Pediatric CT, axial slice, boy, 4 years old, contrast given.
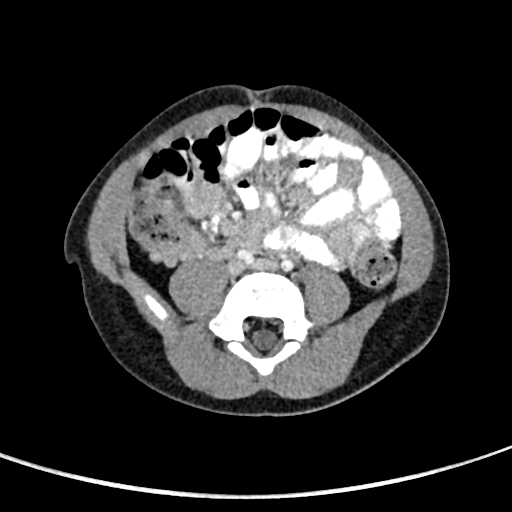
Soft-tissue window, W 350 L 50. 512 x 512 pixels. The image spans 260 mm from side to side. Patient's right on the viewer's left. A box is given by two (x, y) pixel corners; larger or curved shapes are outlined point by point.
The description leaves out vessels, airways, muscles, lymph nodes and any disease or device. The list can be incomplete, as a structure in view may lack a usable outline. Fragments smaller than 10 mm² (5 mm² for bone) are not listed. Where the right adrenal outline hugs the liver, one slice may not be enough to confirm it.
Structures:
The small intestine is at outline (249, 106) (282, 109) (368, 152) (379, 163) (399, 209) (400, 235) (393, 248) (370, 245) (362, 249) (355, 258) (354, 275) (346, 268) (334, 271) (290, 252) (258, 255) (240, 248) (228, 262) (211, 260) (208, 252) (215, 239) (210, 220) (226, 199) (223, 188) (207, 180) (159, 184) (138, 177) (137, 173) (148, 156) (161, 146) (180, 136) (203, 132). Large intestine: outline (137, 178) (160, 186) (207, 182) (221, 189) (222, 204) (197, 220) (197, 227) (210, 243) (204, 255) (179, 261) (172, 268) (149, 259) (147, 250) (130, 235) (127, 225) (128, 199); (356, 247)-(398, 290). Bones at (145, 295)-(166, 319); outline (258, 272) (281, 276) (291, 283) (301, 296) (303, 316) (311, 324) (305, 337) (298, 342) (299, 347) (276, 363) (265, 375) (228, 347) (233, 340) (223, 339) (210, 328) (210, 322) (221, 311) (226, 296) (234, 285) (243, 277) with a hole (248, 315) (281, 318) (284, 322) (284, 337) (297, 341) (287, 343) (271, 358) (254, 358) (239, 343) (244, 338) (242, 320). Skin surface: outline (223, 84) (254, 88) (301, 85) (339, 100) (364, 119) (409, 164) (428, 190) (443, 223) (449, 252) (449, 290) (444, 313) (434, 335) (418, 354) (391, 374) (361, 393) (325, 409) (280, 417) (227, 415) (185, 405) (145, 386) (126, 372) (104, 346) (90, 319) (80, 282) (65, 252) (64, 238) (70, 216) (90, 182) (111, 156) (169, 105) (198, 90).